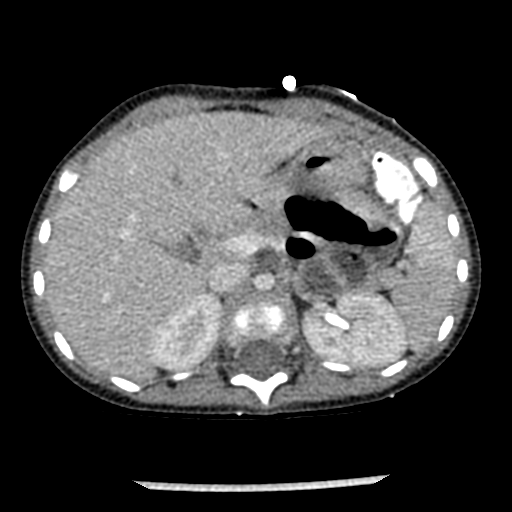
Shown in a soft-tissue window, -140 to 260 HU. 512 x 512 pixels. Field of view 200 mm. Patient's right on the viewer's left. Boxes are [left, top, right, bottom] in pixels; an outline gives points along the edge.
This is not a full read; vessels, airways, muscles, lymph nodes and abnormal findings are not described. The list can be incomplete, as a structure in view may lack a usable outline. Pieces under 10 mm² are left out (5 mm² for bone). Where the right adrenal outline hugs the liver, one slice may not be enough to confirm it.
Transverse CT slice, boy under 2 years old, IV and oral contrast given.
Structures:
- Vertebral canal: [232, 337, 286, 380]
- Liver: outline 199,111 231,111 312,120 326,125 334,134 307,143 276,162 257,188 221,223 199,227 168,244 164,253 169,258 194,269 208,265 205,285 203,291 175,307 151,327 145,349 155,375 147,383 136,383 94,369 68,342 48,303 44,250 62,200 76,184 87,163 102,148 143,124
- Gallbladder: [166, 240, 204, 267]
- Spleen: outline 427,200 437,202 446,216 447,228 455,246 455,286 451,303 432,340 421,352 414,353 409,347 406,324 392,301 391,292 406,271 408,239 418,209
- Stomach: outline 334,137 350,140 361,151 369,168 369,180 366,183 359,184 333,178 308,178 278,187 267,200 258,195 258,188 275,165 305,146
- Pancreas: outline 269,208 278,212 287,224 287,230 280,239 265,237 250,231 239,231 216,243 224,234 237,224
- Duodenum: outline 252,195 255,195 261,199 265,203 265,206 257,213 234,224 210,245 202,245 198,243 190,235 196,230 219,226 224,223 239,209 244,199
- Small bowel: outline 313,179 349,182 357,186 379,203 395,222 404,239 401,255 395,262 403,275 389,290 355,287 340,294 333,302 309,301 296,294 282,246 289,229 288,222 277,208 268,207 266,203 279,188
- Large bowel: outline 369,148 382,150 402,161 419,182 425,197 409,224 403,223 393,208 376,191 370,163 366,157 366,151
- Right kidney: outline 204,293 215,294 222,306 219,334 209,354 195,367 181,372 166,371 149,363 145,355 146,346 155,326 185,302
- Left kidney: outline 355,289 368,290 384,297 403,322 407,346 402,355 389,365 358,369 324,359 315,353 304,335 300,321 307,308 315,309 330,326 349,331 352,323 336,306 342,295
- Bone: [33, 271, 44, 295]; [38, 219, 50, 243]; [54, 332, 73, 359]; [58, 170, 77, 191]; [111, 377, 139, 391]; [174, 372, 188, 379]; outline 278,372 283,372 287,376 287,379 274,387 269,394 267,403 264,403 251,388 246,385 236,385 231,381 232,378 238,374 245,374 255,380 265,381; [234, 309, 253, 333]; [257, 306, 283, 330]; [324, 361, 349, 371]; [382, 360, 406, 376]; [413, 158, 436, 186]; [438, 315, 453, 340]; [447, 214, 459, 236]; [456, 259, 467, 281]
- Body surface (skin): outline 179,83 281,90 293,90 307,84 332,86 393,119 439,159 469,211 479,246 481,282 475,309 465,332 437,368 416,383 377,401 270,415 129,409 89,393 58,369 36,338 22,298 22,246 34,206 58,163 101,118 140,92